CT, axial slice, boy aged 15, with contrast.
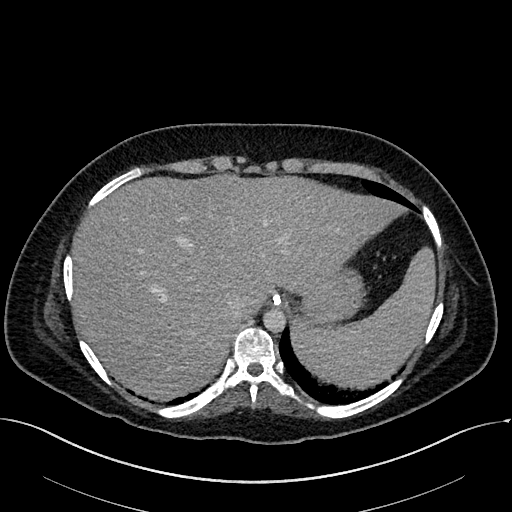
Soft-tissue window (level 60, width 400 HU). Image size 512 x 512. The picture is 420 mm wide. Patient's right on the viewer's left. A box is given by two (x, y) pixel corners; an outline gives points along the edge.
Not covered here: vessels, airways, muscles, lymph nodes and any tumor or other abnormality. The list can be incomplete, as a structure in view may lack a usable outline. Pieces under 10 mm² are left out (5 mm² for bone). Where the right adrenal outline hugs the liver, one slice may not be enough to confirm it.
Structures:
Liver: outline (216, 175) (298, 177) (344, 192) (389, 200) (408, 210) (308, 293) (299, 294) (275, 284) (261, 307) (254, 312) (248, 311) (238, 298) (228, 299) (227, 309) (236, 324) (217, 373) (200, 387) (181, 396) (169, 400) (152, 399) (119, 381) (78, 328) (74, 314) (74, 240) (86, 214) (121, 188) (154, 177) (187, 181)
Spinal canal: (247, 363)-(262, 375)
Esophagus: (267, 292)-(288, 308)
Left lung: outline (284, 333) (287, 334) (291, 352) (299, 365) (315, 382) (317, 386) (320, 388) (332, 388) (338, 394) (338, 398) (340, 400) (338, 403) (328, 403) (313, 397) (304, 390) (289, 373) (280, 354) (280, 341); outline (365, 182) (376, 182) (378, 184) (386, 186) (402, 196) (408, 202) (408, 204) (405, 205) (393, 199) (388, 199) (386, 197) (375, 195) (367, 189) (364, 184)
Spleen: outline (426, 245) (433, 252) (435, 264) (433, 302) (425, 329) (402, 365) (386, 379) (361, 389) (332, 384) (310, 372) (292, 346) (292, 320) (297, 317) (315, 327) (330, 328) (367, 318) (398, 290) (413, 256)
Stomach: outline (346, 264) (360, 270) (365, 278) (366, 297) (359, 311) (351, 319) (331, 326) (316, 326) (303, 319) (299, 314) (302, 298) (324, 285)
Bones: (64, 257)-(72, 298); outline (81, 341) (84, 342) (90, 348) (97, 358) (105, 372) (109, 383) (106, 382) (98, 374) (84, 355) (80, 347); outline (136, 168) (140, 170) (139, 175) (126, 180) (100, 200) (91, 205) (90, 204) (93, 197) (106, 184); outline (248, 328) (262, 330) (270, 337) (274, 356) (272, 369) (287, 386) (286, 388) (293, 390) (294, 396) (281, 393) (268, 381) (252, 382) (243, 379) (234, 385) (225, 386) (220, 393) (205, 405) (189, 414) (167, 417) (159, 412) (164, 408) (183, 404) (214, 385) (222, 377) (229, 359) (233, 362) (233, 366) (224, 380) (225, 383) (238, 370) (238, 364) (234, 358) (236, 338) with a hole (251, 361) (258, 361) (263, 366) (264, 370) (257, 377) (251, 376) (246, 371) (247, 365); (250, 384)-(257, 401); (277, 362)-(282, 371); outline (398, 380) (401, 381) (400, 383) (389, 395) (377, 403) (354, 414) (344, 417) (329, 417) (326, 415) (322, 415) (317, 410) (321, 407) (344, 406) (358, 402) (379, 392); outline (425, 207) (431, 213) (437, 225) (440, 237) (439, 245) (424, 218); outline (440, 304) (442, 306) (441, 317) (432, 336) (426, 342) (426, 332) (430, 320) (435, 309)
Skin surface: outline (211, 122) (320, 124) (347, 128) (386, 140) (418, 160) (457, 205) (489, 273) (497, 310) (497, 335) (485, 366) (468, 381) (438, 399) (396, 419) (341, 437) (308, 439) (286, 445) (262, 445) (235, 439) (182, 439) (146, 431) (96, 413) (25, 373) (14, 362) (6, 346) (2, 315) (18, 257) (44, 211) (77, 172) (123, 140) (158, 128)